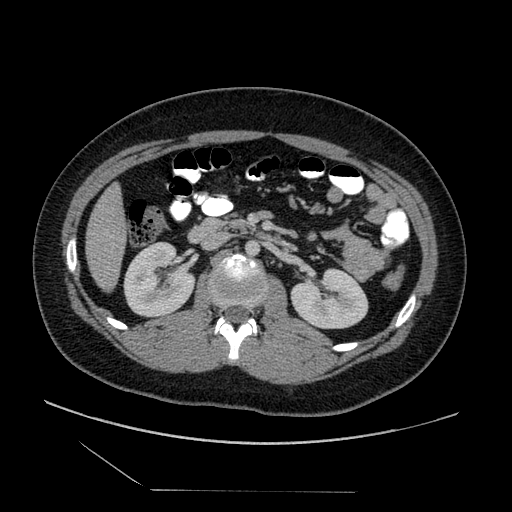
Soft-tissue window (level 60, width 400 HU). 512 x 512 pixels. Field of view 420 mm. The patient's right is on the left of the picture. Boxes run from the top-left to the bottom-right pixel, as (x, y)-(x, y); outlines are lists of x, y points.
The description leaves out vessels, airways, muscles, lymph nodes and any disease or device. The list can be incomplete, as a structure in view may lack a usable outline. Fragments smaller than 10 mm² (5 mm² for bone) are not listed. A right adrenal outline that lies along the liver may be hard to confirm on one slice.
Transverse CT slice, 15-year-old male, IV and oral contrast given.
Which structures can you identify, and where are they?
The liver is at outline (114, 180) (119, 182) (124, 203) (126, 242) (117, 284) (114, 290) (108, 293) (100, 287) (89, 269) (85, 238) (90, 214) (102, 192). Right kidney at outline (159, 242) (172, 245) (176, 254) (170, 264) (159, 268) (155, 273) (158, 286) (164, 287) (170, 275) (177, 271) (191, 274) (194, 284) (187, 299) (177, 309) (159, 316) (141, 315) (132, 310) (128, 304) (124, 291) (124, 279) (132, 260) (147, 247). Large bowel: outline (137, 195) (140, 195) (155, 204) (169, 222) (170, 227) (164, 236) (154, 239) (142, 247) (134, 249) (131, 247) (129, 240) (127, 207) (129, 200); outline (402, 262) (405, 263) (405, 274) (400, 289) (397, 292) (392, 292) (382, 287) (382, 283) (392, 269). The small bowel is at outline (201, 145) (225, 146) (230, 150) (233, 161) (227, 167) (203, 173) (194, 186) (195, 190) (224, 194) (231, 199) (233, 207) (221, 215) (208, 215) (200, 213) (200, 207) (195, 203) (193, 213) (177, 223) (167, 210) (173, 200) (166, 191) (166, 179) (171, 172) (172, 156) (175, 151) (182, 148); outline (272, 153) (276, 153) (280, 155) (282, 158) (282, 166) (278, 171) (268, 175) (261, 181) (254, 181) (246, 179) (244, 177) (247, 165) (251, 164) (262, 156); outline (306, 155) (321, 158) (328, 167) (335, 163) (354, 166) (368, 184) (376, 184) (393, 194) (407, 215) (409, 239) (395, 251) (387, 268) (364, 282) (360, 282) (340, 264) (340, 243) (321, 238) (318, 233) (338, 226) (347, 219) (353, 234) (379, 248) (380, 229) (364, 216) (370, 203) (362, 191) (345, 194) (336, 202) (330, 202) (326, 198) (330, 180) (325, 174) (307, 179) (298, 173) (297, 162). Duodenum at outline (208, 217) (223, 219) (226, 220) (227, 223) (222, 228) (214, 230) (198, 241) (189, 241) (187, 236) (190, 230); outline (258, 231) (264, 232) (271, 236) (280, 237) (296, 246) (297, 250) (294, 250) (288, 246) (275, 244) (267, 239) (260, 237) (256, 234). Vertebral canal at outline (230, 304) (240, 304) (245, 306) (247, 309) (246, 316) (242, 320) (237, 322) (231, 320) (226, 314) (226, 308). The pancreas is at (229, 220)-(246, 227). The left kidney is at outline (328, 268) (342, 271) (353, 278) (365, 296) (367, 302) (365, 314) (349, 326) (325, 328) (314, 325) (303, 318) (292, 304) (291, 289) (297, 282) (301, 281) (315, 286) (322, 297) (330, 296) (331, 292) (323, 281) (323, 274). The bone is at outline (72, 240) (75, 243) (74, 245) (76, 262) (75, 267) (72, 270) (69, 267) (67, 261) (68, 245); (107, 318)-(126, 329); outline (220, 318) (223, 318) (224, 322) (229, 324) (235, 332) (243, 324) (247, 323) (248, 320) (253, 319) (255, 322) (256, 331) (254, 333) (252, 332) (249, 335) (247, 335) (241, 341) (238, 348) (238, 356) (235, 359) (232, 359) (228, 356) (230, 352) (229, 342) (218, 330) (215, 330) (216, 324); outline (235, 254) (239, 254) (245, 258) (245, 261) (241, 263) (241, 265) (244, 268) (248, 268) (250, 266) (249, 264) (251, 261) (255, 263) (254, 267) (249, 268) (239, 278) (237, 276) (231, 275) (231, 273) (225, 267) (226, 262) (224, 260) (226, 258) (230, 258); (334, 343)-(356, 350); outline (412, 296) (415, 299) (414, 307) (408, 317) (397, 326) (396, 322) (399, 313). The body surface (skin) is at outline (235, 86) (310, 92) (345, 102) (380, 118) (423, 153) (445, 185) (457, 211) (465, 242) (467, 268) (461, 304) (447, 339) (414, 379) (382, 399) (350, 413) (333, 417) (282, 418) (234, 408) (174, 405) (121, 391) (75, 367) (58, 350) (44, 324) (34, 287) (32, 250) (40, 212) (65, 166) (94, 137) (140, 108) (181, 94).